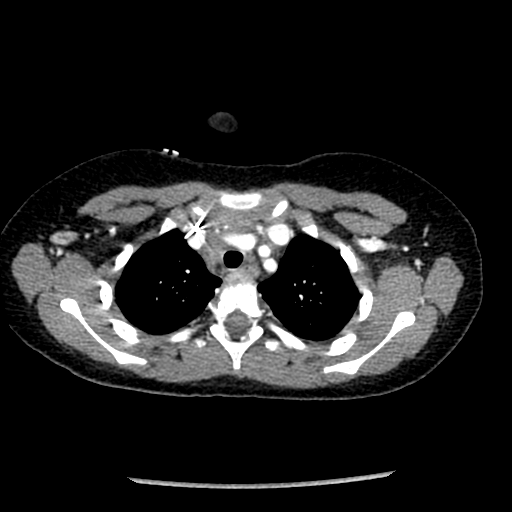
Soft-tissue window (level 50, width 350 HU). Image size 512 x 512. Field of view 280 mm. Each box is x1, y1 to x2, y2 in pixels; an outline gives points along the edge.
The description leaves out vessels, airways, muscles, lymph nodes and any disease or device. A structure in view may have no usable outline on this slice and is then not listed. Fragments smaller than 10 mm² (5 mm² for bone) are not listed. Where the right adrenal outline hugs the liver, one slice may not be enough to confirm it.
CT, axial slice, 5-year-old male, IV and oral contrast given.
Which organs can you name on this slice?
Right lung, spinal canal, esophagus and left lung.
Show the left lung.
Outline [301, 237, 312, 238, 332, 248, 345, 263, 357, 291, 357, 301, 349, 318, 336, 332, 322, 339, 303, 337, 286, 326, 258, 288, 278, 271, 290, 243].
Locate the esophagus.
At x1=239 y1=263 x2=259 y2=275.
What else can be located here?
- Right lung: outline [172, 230, 182, 234, 206, 270, 220, 281, 199, 313, 170, 331, 151, 333, 124, 314, 118, 304, 116, 287, 130, 259, 145, 244]
- Spinal canal: x1=225 y1=312 x2=250 y2=336
- Skeleton: outline [65, 298, 73, 299, 77, 303, 84, 321, 103, 341, 118, 351, 142, 358, 145, 360, 145, 363, 120, 363, 113, 354, 102, 345, 74, 315, 64, 311, 61, 308, 60, 302]; x1=97 y1=281 x2=112 y2=309; outline [112, 319, 125, 322, 131, 326, 135, 331, 135, 337, 137, 341, 128, 344, 123, 338, 120, 337, 114, 329, 114, 324, 110, 321]; x1=114 y1=245 x2=133 y2=269; x1=160 y1=218 x2=175 y2=233; x1=177 y1=334 x2=185 y2=339; x1=195 y1=208 x2=203 y2=213; x1=197 y1=340 x2=203 y2=345; outline [255, 320, 255, 325, 259, 326, 262, 329, 262, 332, 245, 349, 239, 358, 239, 367, 236, 369, 233, 365, 234, 360, 231, 355, 211, 332, 210, 327, 215, 324, 223, 328, 227, 334, 226, 336, 224, 336, 226, 340, 231, 343, 241, 344, 247, 342, 250, 339, 249, 332, 254, 325]; x1=217 y1=284 x2=261 y2=317; x1=221 y1=192 x2=260 y2=209; x1=266 y1=341 x2=277 y2=349; x1=272 y1=326 x2=302 y2=348; x1=274 y1=201 x2=286 y2=215; x1=303 y1=224 x2=317 y2=236; outline [404, 311, 408, 311, 413, 314, 415, 318, 413, 323, 396, 332, 381, 347, 363, 361, 355, 372, 350, 374, 342, 371, 324, 371, 324, 368, 328, 366, 333, 366, 339, 363, 355, 360, 369, 353, 386, 337, 392, 328, 397, 315]; outline [349, 333, 353, 334, 355, 340, 348, 349, 338, 355, 329, 354, 328, 353, 331, 350, 333, 343, 338, 338, 343, 337]; x1=337 y1=243 x2=358 y2=271; x1=359 y1=289 x2=372 y2=320
- Outer skin contour: outline [127, 148, 168, 150, 196, 160, 240, 165, 287, 163, 328, 152, 360, 152, 400, 164, 445, 194, 471, 225, 481, 255, 483, 276, 477, 313, 459, 343, 427, 375, 406, 387, 372, 397, 346, 400, 180, 397, 109, 387, 83, 379, 33, 350, 14, 331, 1, 298, 1, 227, 33, 192, 52, 178, 90, 158]; x1=211 y1=114 x2=233 y2=131